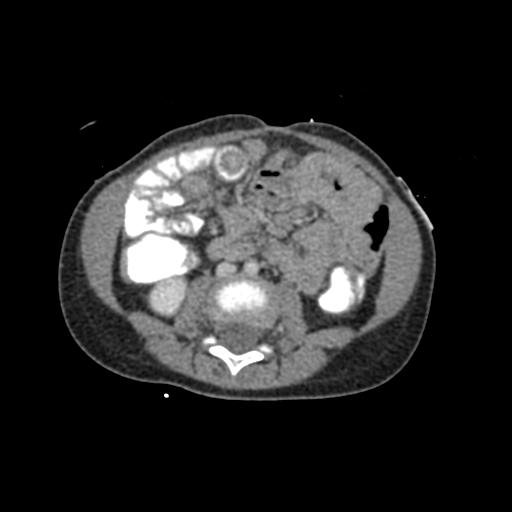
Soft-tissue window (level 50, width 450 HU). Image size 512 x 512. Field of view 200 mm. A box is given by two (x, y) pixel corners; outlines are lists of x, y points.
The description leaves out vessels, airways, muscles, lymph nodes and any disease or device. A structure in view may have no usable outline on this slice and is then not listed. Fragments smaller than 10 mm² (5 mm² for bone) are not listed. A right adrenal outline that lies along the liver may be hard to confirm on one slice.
Axial CT, male under 2 years old, with intravenous and bladder contrast.
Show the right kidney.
Outline (170, 278) (181, 278) (185, 280) (187, 283) (187, 289) (183, 301) (177, 312) (171, 317) (162, 317) (155, 314) (150, 309) (148, 305) (148, 295) (156, 284).
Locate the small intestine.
Outline (251, 136) (262, 138) (274, 150) (290, 146) (301, 156) (312, 150) (329, 152) (362, 169) (381, 187) (391, 208) (391, 221) (379, 265) (371, 278) (353, 263) (335, 263) (329, 268) (322, 289) (314, 295) (307, 295) (271, 267) (259, 253) (237, 261) (211, 261) (203, 251) (204, 246) (224, 233) (216, 215) (194, 237) (159, 231) (145, 231) (131, 239) (127, 237) (122, 219) (123, 205) (132, 181) (142, 170) (156, 160) (186, 148) (239, 145) (242, 139).
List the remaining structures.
Liver: (120, 230)-(129, 284)
Large intestine: outline (147, 233) (171, 234) (191, 241) (199, 252) (199, 267) (188, 273) (166, 277) (145, 285) (134, 283) (126, 273) (127, 245); outline (341, 264) (350, 265) (358, 269) (366, 279) (365, 295) (360, 306) (354, 313) (346, 317) (327, 315) (320, 310) (317, 303) (318, 295) (329, 285) (330, 270) (334, 266)
Skeleton: outline (215, 345) (220, 345) (232, 354) (237, 356) (253, 350) (260, 351) (263, 346) (267, 347) (270, 351) (263, 351) (262, 353) (264, 356) (260, 360) (253, 361) (243, 366) (235, 374) (232, 374) (228, 365) (220, 357) (214, 355) (209, 351) (209, 349); outline (243, 281) (248, 284) (252, 284) (255, 287) (257, 286) (259, 288) (264, 295) (265, 300) (263, 303) (260, 306) (252, 306) (249, 309) (245, 306) (241, 306) (238, 309) (232, 309) (230, 311) (224, 309) (219, 303) (217, 297) (220, 291) (229, 284) (234, 284) (236, 282) (239, 283)
Outer skin contour: outline (222, 115) (247, 115) (284, 125) (323, 123) (343, 129) (381, 157) (420, 204) (430, 224) (434, 243) (434, 283) (428, 315) (408, 361) (381, 384) (364, 391) (323, 398) (218, 398) (118, 374) (86, 354) (73, 337) (59, 297) (59, 260) (69, 220) (80, 199) (102, 175) (163, 134)